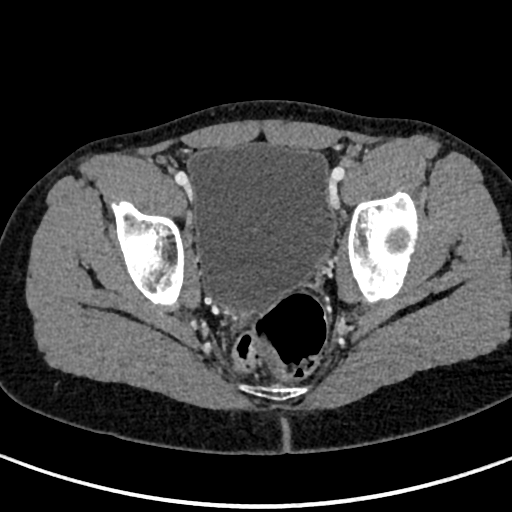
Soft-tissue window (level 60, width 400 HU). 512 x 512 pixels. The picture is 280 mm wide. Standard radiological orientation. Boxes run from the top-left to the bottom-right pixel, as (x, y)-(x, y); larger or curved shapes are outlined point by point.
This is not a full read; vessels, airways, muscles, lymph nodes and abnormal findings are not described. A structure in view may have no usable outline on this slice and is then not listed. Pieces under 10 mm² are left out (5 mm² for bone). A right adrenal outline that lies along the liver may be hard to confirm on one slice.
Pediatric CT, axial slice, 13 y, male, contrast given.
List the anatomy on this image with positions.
The large intestine is at (231, 328)-(262, 373). Urinary bladder at outline (258, 142) (323, 155) (336, 229) (331, 250) (307, 279) (252, 312) (239, 314) (221, 307) (204, 291) (187, 161) (202, 150). Rectum: outline (297, 289) (310, 290) (321, 299) (329, 318) (330, 333) (313, 373) (303, 381) (283, 382) (269, 372) (251, 325) (263, 310). The bones are at outline (122, 201) (130, 203) (145, 215) (165, 217) (177, 228) (183, 250) (183, 277) (179, 293) (171, 304) (154, 303) (138, 288) (128, 271) (117, 236) (116, 217) (112, 207) (112, 204) (118, 205); outline (242, 385) (259, 385) (268, 387) (274, 386) (277, 388) (284, 389) (305, 388) (305, 391) (298, 395) (277, 401) (275, 399) (261, 397) (254, 393) (249, 393) (240, 388) (240, 386); outline (397, 192) (409, 196) (416, 212) (417, 231) (413, 251) (397, 292) (389, 298) (369, 301) (360, 289) (350, 263) (348, 239) (352, 218) (359, 204) (385, 199). Skin surface at outline (246, 100) (295, 100) (368, 117) (419, 120) (450, 132) (510, 174) (510, 403) (432, 433) (376, 447) (325, 455) (256, 459) (163, 451) (77, 431) (39, 417) (1, 393) (0, 235) (1, 226) (22, 197) (47, 172) (85, 144) (156, 126) (212, 106).